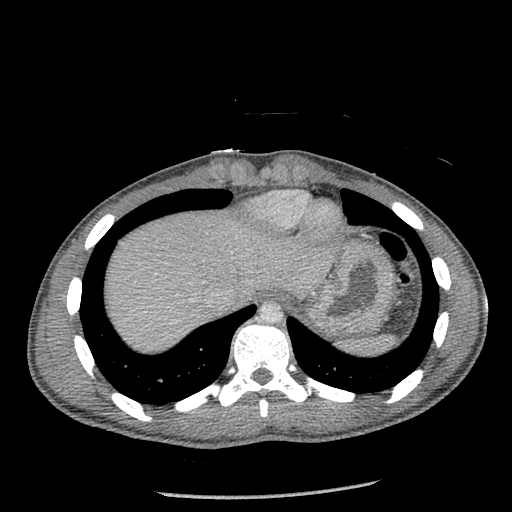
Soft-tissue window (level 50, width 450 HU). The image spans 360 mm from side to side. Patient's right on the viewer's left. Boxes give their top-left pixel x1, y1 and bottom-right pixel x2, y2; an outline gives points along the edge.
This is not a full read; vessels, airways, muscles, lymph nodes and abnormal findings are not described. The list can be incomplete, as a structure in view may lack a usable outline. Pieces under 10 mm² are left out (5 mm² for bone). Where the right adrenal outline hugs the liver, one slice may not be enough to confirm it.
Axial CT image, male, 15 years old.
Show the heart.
Outline [284, 185, 311, 186, 334, 193, 343, 210, 343, 225, 338, 235, 325, 243, 299, 243, 260, 231, 239, 216, 236, 204, 243, 195, 259, 188].
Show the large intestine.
Outline [377, 230, 390, 232, 398, 236, 405, 243, 415, 272, 415, 280, 412, 286, 405, 288, 400, 285, 398, 280, 398, 269, 396, 263, 391, 255, 372, 233, 373, 231].
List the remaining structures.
- Right lung: outline [210, 189, 226, 190, 231, 196, 228, 203, 222, 207, 183, 209, 148, 219, 115, 241, 103, 271, 103, 311, 118, 338, 131, 352, 140, 356, 159, 356, 176, 347, 201, 326, 248, 306, 255, 310, 236, 327, 225, 364, 209, 384, 176, 401, 143, 403, 118, 390, 100, 370, 92, 354, 80, 317, 82, 280, 96, 245, 127, 214, 167, 194]
- Liver: outline [202, 210, 221, 212, 266, 236, 297, 246, 323, 246, 342, 236, 344, 240, 326, 275, 302, 299, 275, 285, 261, 285, 255, 290, 250, 303, 198, 325, 165, 351, 155, 354, 138, 351, 119, 334, 106, 310, 104, 280, 110, 257, 122, 238, 139, 226, 164, 216]
- Spinal canal: x1=251 y1=369 x2=271 y2=383
- Esophagus: x1=257 y1=287 x2=277 y2=301
- Left lung: outline [344, 189, 374, 200, 412, 228, 429, 257, 437, 284, 437, 315, 425, 354, 402, 379, 377, 391, 351, 391, 309, 375, 296, 358, 288, 331, 288, 320, 292, 318, 342, 354, 362, 359, 379, 358, 398, 349, 418, 321, 424, 285, 416, 254, 397, 231, 371, 223, 350, 223, 344, 212, 341, 193]
- Stomach: outline [356, 238, 376, 242, 391, 259, 395, 271, 394, 298, 386, 319, 375, 331, 359, 336, 336, 336, 314, 326, 308, 319, 307, 307, 332, 278, 345, 246]
- Spleen: x1=333 y1=333 x2=399 y2=355
- Skeleton: x1=66 y1=278 x2=81 y2=313; outline [77, 336, 80, 337, 86, 343, 91, 353, 93, 359, 91, 373, 86, 371, 76, 353, 74, 339]; outline [108, 214, 112, 216, 113, 222, 105, 233, 94, 244, 90, 247, 87, 247, 86, 238, 89, 233, 98, 221]; outline [114, 394, 121, 394, 138, 403, 142, 411, 149, 417, 149, 419, 147, 421, 143, 421, 125, 412, 114, 402, 112, 398]; outline [253, 324, 272, 326, 285, 335, 289, 347, 285, 369, 308, 393, 307, 396, 302, 401, 296, 402, 279, 390, 263, 386, 258, 390, 244, 392, 229, 405, 223, 405, 217, 396, 208, 393, 203, 403, 197, 407, 189, 411, 178, 410, 176, 405, 181, 400, 209, 386, 221, 389, 232, 380, 238, 371, 234, 358, 234, 342, 243, 328] with a hole [259, 367, 265, 367, 273, 374, 262, 387, 250, 377]; x1=260 y1=400 x2=267 y2=416; outline [312, 380, 333, 388, 350, 392, 353, 396, 349, 401, 343, 402, 326, 399, 322, 397, 319, 392, 311, 385, 310, 382]; outline [417, 370, 421, 372, 421, 378, 417, 385, 402, 398, 390, 403, 389, 400, 392, 396, 394, 388, 402, 380]; outline [397, 202, 410, 209, 419, 218, 421, 221, 421, 227, 418, 228, 410, 225, 394, 211, 393, 206]; x1=432 y1=258 x2=450 y2=289; x1=434 y1=313 x2=448 y2=345
- Outer skin contour: outline [218, 150, 253, 153, 301, 150, 339, 160, 391, 182, 438, 216, 473, 260, 487, 299, 485, 339, 461, 382, 436, 404, 401, 423, 357, 437, 322, 443, 261, 441, 220, 449, 196, 449, 137, 439, 93, 427, 56, 408, 34, 382, 27, 358, 32, 309, 55, 253, 74, 227, 106, 198, 154, 172]